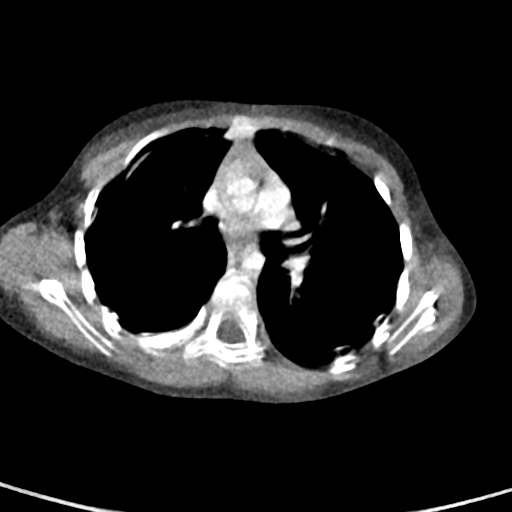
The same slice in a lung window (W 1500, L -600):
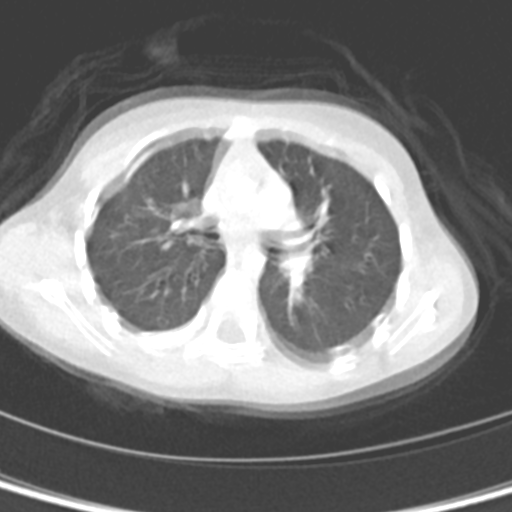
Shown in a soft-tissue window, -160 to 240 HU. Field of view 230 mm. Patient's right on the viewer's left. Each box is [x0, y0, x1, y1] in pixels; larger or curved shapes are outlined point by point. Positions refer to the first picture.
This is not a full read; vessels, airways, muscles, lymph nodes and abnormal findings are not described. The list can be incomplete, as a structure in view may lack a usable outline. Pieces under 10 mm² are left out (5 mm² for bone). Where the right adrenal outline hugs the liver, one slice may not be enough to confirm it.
Axial CT, 5 y, girl, with contrast.
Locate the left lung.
Outline 270,138 299,142 352,166 371,182 397,226 401,270 390,305 372,320 368,337 358,337 332,347 327,361 309,361 279,347 258,299 258,282 269,245 276,245 284,251 279,267 289,280 288,304 291,306 302,298 302,284 312,268 312,249 319,241 313,236 328,218 328,200 325,199 317,210 319,218 315,226 305,226 294,206 290,187 256,146 259,140.
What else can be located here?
Right lung: outline 178,134 197,134 205,138 217,135 227,144 201,199 200,212 188,219 174,219 170,226 171,230 182,232 213,223 225,250 225,266 189,321 163,331 134,330 121,323 118,313 98,293 88,265 86,236 96,219 100,195 125,183 155,150 158,146 152,146 155,143 168,141
Thymus: outline 239,142 248,143 256,151 268,169 259,175 251,176 241,158 236,154 229,163 223,177 218,182 216,182 216,175 225,155 233,145
Esophagus: [235, 268, 255, 278]
Bone: outline 44,279 54,279 62,285 65,296 69,302 64,300 63,302 65,306 85,332 107,353 105,353 88,338 72,318 61,307 49,301 41,294 38,289 33,287 33,284 37,285; [74, 231, 85, 266]; [74, 309, 98, 334]; [81, 270, 95, 302]; [84, 189, 98, 225]; [102, 307, 120, 337]; outline 154,133 159,134 143,145 126,162 126,158 135,145 147,136; outline 202,308 204,308 205,310 203,321 193,331 184,343 180,345 170,345 162,348 157,348 155,350 155,354 147,353 141,348 138,339 144,337 144,334 150,337 159,334 173,333 182,330 192,323; outline 232,268 237,276 249,281 249,283 241,282 249,292 249,298 246,297 242,303 250,312 255,313 254,341 261,348 256,353 260,357 258,360 225,362 225,365 220,365 215,356 210,353 204,352 185,357 186,346 205,333 213,313 217,313 221,309 222,306 213,301 213,296 220,281 226,278 227,272 with a hole 226,311 232,311 239,319 239,324 246,338 245,342 227,344 215,336 217,327; [227, 119, 254, 136]; [331, 356, 353, 373]; [373, 321, 388, 346]; [375, 177, 390, 203]; outline 429,291 432,291 437,295 431,305 431,307 434,310 434,320 431,323 432,328 427,331 419,329 394,352 391,353 392,350 414,328 422,314 427,309 424,308 417,313 393,338 391,338 412,315 423,295; [397, 269, 409, 309]; [400, 224, 412, 259]
Body surface (skin): outline 178,99 323,104 358,114 389,134 408,157 435,217 471,275 475,304 464,328 439,352 409,369 327,399 276,406 158,395 73,364 2,325 1,221 44,195 87,141 105,125 141,106